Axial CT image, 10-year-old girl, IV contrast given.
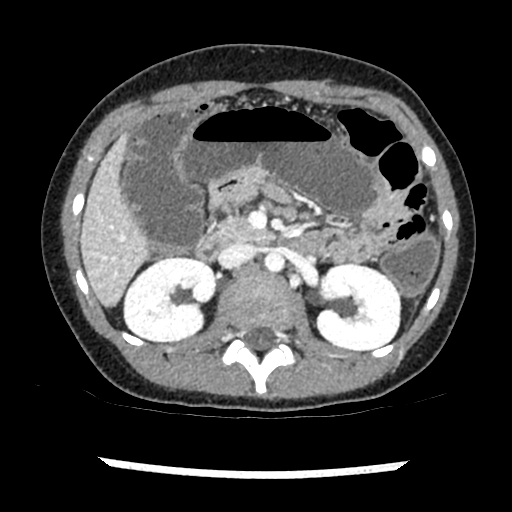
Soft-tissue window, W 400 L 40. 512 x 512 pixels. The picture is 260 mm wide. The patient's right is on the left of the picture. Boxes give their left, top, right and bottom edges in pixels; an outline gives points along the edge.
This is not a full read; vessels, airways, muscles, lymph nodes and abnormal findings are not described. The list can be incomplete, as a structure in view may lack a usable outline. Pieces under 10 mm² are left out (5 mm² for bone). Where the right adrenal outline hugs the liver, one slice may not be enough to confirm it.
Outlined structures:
Spinal canal at left=244, top=327, right=273, bottom=349. Liver at outline (123, 134) (126, 140) (118, 183) (127, 210) (143, 233) (146, 253) (116, 303) (105, 306) (95, 295) (84, 266) (82, 224) (100, 165). The pancreas is at left=219, top=216, right=267, bottom=240. Duodenum at outline (215, 233) (226, 236) (233, 242) (224, 247) (218, 253) (214, 260) (199, 260) (196, 257) (196, 254) (200, 246) (208, 236); left=281, top=230, right=317, bottom=255. Small intestine at outline (269, 105) (288, 108) (313, 118) (340, 136) (345, 147) (367, 163) (374, 162) (393, 144) (410, 142) (419, 157) (422, 176) (428, 187) (424, 208) (427, 231) (366, 261) (334, 265) (329, 252) (319, 254) (320, 230) (343, 228) (351, 233) (360, 230) (350, 217) (330, 210) (312, 197) (289, 187) (287, 189) (294, 200) (290, 204) (280, 203) (258, 192) (233, 211) (210, 210) (207, 184) (188, 178) (180, 167) (182, 150) (190, 131) (197, 123) (219, 111). Large intestine: outline (206, 101) (221, 102) (225, 106) (193, 124) (178, 157) (183, 177) (197, 183) (203, 192) (201, 235) (187, 255) (150, 260) (146, 235) (128, 207) (120, 186) (120, 170) (128, 140) (141, 122) (155, 114); outline (346, 107) (360, 107) (382, 118) (393, 119) (404, 131) (406, 139) (392, 143) (373, 160) (369, 161) (360, 157) (347, 146) (346, 131) (334, 118) (335, 109); left=380, top=237, right=438, bottom=298. The right kidney is at outline (178, 257) (191, 258) (207, 265) (214, 276) (213, 294) (205, 302) (197, 301) (194, 290) (180, 284) (167, 293) (175, 306) (197, 305) (203, 315) (203, 325) (196, 333) (178, 341) (155, 342) (144, 339) (134, 333) (124, 320) (126, 292) (149, 267) (159, 261). Left kidney at outline (341, 264) (356, 264) (374, 269) (387, 277) (397, 290) (400, 302) (399, 326) (395, 335) (380, 347) (363, 351) (347, 349) (330, 342) (318, 330) (316, 322) (321, 312) (330, 309) (348, 317) (357, 310) (351, 295) (327, 299) (320, 293) (322, 277) (329, 269). Skeleton at left=72, top=194, right=83, bottom=214; left=76, top=270, right=88, bottom=293; left=123, top=333, right=142, bottom=345; outline (235, 340) (243, 342) (244, 346) (256, 358) (259, 364) (261, 364) (264, 358) (280, 344) (283, 344) (289, 348) (293, 361) (289, 364) (279, 365) (274, 368) (266, 378) (265, 391) (259, 393) (256, 390) (256, 383) (254, 379) (242, 364) (237, 361) (226, 364) (222, 359) (229, 346); left=373, top=345, right=392, bottom=357; left=422, top=146, right=435, bottom=166; left=426, top=288, right=439, bottom=309; left=442, top=210, right=452, bottom=230. Outer skin contour: outline (221, 44) (300, 46) (349, 56) (383, 68) (404, 81) (419, 96) (459, 160) (475, 221) (475, 254) (467, 293) (445, 343) (431, 362) (414, 377) (380, 397) (289, 412) (207, 409) (145, 401) (122, 391) (99, 372) (56, 303) (42, 255) (42, 212) (54, 170) (76, 129) (101, 99) (138, 72) (167, 58).